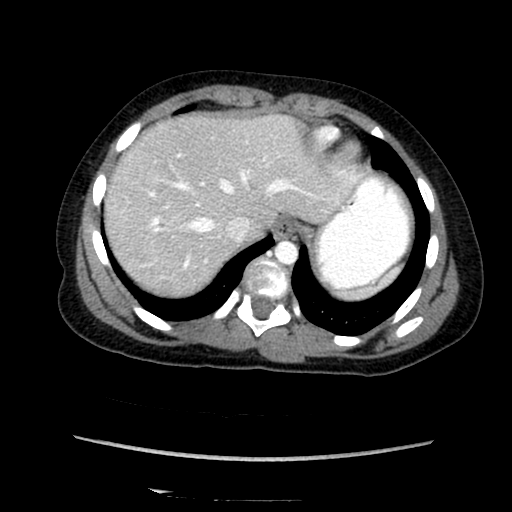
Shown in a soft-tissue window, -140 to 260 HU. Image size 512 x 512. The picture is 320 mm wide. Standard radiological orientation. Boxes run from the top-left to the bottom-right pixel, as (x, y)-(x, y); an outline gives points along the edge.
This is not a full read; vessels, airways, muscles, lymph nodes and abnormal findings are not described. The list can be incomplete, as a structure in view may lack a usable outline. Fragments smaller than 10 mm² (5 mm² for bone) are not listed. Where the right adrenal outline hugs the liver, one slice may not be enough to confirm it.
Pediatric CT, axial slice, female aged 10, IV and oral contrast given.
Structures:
Liver at outline (270, 114) (287, 115) (300, 121) (302, 147) (308, 158) (323, 171) (362, 172) (342, 202) (318, 223) (280, 211) (262, 236) (234, 251) (204, 285) (190, 293) (164, 294) (136, 281) (115, 255) (105, 223) (108, 188) (128, 149) (148, 130) (170, 118) (245, 118). The right lung is at outline (264, 240) (269, 240) (269, 245) (245, 263) (239, 280) (225, 299) (215, 308) (180, 319) (162, 317) (150, 310) (148, 306) (154, 299) (181, 302) (201, 294) (216, 280) (234, 258). Spinal canal at (252, 298)-(273, 317). Esophagus at (275, 220)-(294, 238). Left lung at outline (376, 141) (386, 144) (401, 160) (423, 202) (428, 220) (425, 256) (414, 287) (390, 314) (364, 331) (343, 334) (323, 327) (305, 315) (294, 291) (292, 276) (304, 253) (313, 280) (328, 299) (341, 304) (358, 304) (387, 290) (406, 268) (416, 242) (416, 212) (400, 181) (386, 169) (374, 164) (372, 148). Heart at (304, 120)-(365, 170). Stomach at outline (371, 176) (391, 182) (405, 199) (411, 220) (408, 243) (399, 260) (374, 283) (353, 289) (336, 289) (320, 279) (314, 237) (348, 200) (358, 184). Spleen: outline (401, 264) (403, 265) (397, 275) (387, 285) (368, 297) (362, 299) (345, 299) (338, 297) (332, 293) (333, 291) (344, 292) (372, 287) (376, 285) (391, 270). Skeleton: outline (94, 230) (97, 231) (101, 237) (108, 264) (102, 263) (95, 252) (91, 239) (92, 232); (92, 175)-(106, 205); outline (138, 123) (139, 129) (134, 139) (128, 146) (118, 151) (116, 149) (116, 144) (120, 137) (127, 129) (134, 124); outline (135, 308) (141, 308) (156, 316) (165, 322) (170, 328) (168, 330) (163, 330) (150, 325) (136, 313) (134, 309); outline (234, 291) (237, 292) (238, 298) (232, 307) (224, 316) (217, 318) (215, 317) (216, 312) (228, 300); outline (245, 295) (248, 295) (250, 297) (252, 315) (255, 319) (260, 321) (267, 320) (276, 307) (279, 304) (281, 304) (289, 314) (289, 320) (283, 324) (272, 326) (264, 330) (257, 336) (251, 327) (242, 320) (237, 313) (238, 308) (241, 305); (258, 260)-(287, 297); (293, 304)-(299, 313); (334, 336)-(359, 346); (371, 127)-(383, 137); outline (419, 288) (420, 294) (414, 305) (405, 315) (395, 322) (394, 318) (398, 309) (410, 295); outline (418, 317) (420, 317) (422, 320) (417, 326) (400, 337) (397, 335) (396, 332) (402, 324); outline (419, 178) (427, 184) (432, 193) (434, 200) (434, 208) (431, 211) (427, 207) (420, 192) (418, 186); (426, 235)-(438, 267). The outer skin contour is at outline (201, 70) (243, 70) (346, 84) (382, 100) (413, 126) (440, 158) (457, 185) (481, 253) (481, 305) (472, 326) (459, 340) (399, 371) (360, 376) (164, 365) (107, 351) (86, 341) (70, 328) (58, 306) (61, 269) (56, 225) (62, 198) (76, 167) (105, 126) (140, 92) (166, 78).